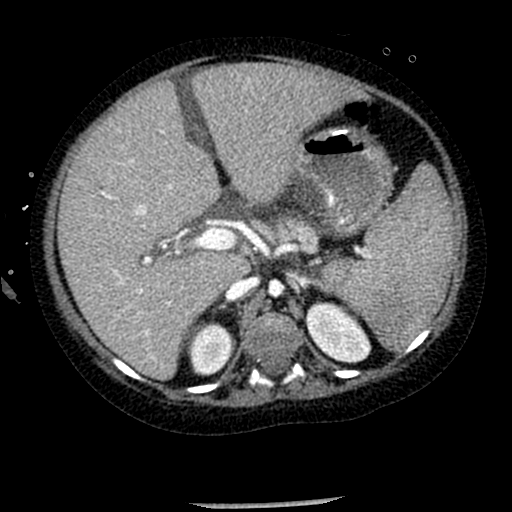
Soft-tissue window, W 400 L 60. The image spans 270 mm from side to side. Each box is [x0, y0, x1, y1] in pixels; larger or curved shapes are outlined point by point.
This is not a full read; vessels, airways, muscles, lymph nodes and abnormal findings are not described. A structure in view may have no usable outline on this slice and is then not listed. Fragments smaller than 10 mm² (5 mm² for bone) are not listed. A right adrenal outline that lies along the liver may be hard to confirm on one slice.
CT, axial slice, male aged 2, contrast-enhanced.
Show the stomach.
Outline 346,124 365,129 383,147 393,169 393,188 385,208 365,230 353,237 338,237 329,231 326,224 324,193 294,167 294,158 296,146 313,133.
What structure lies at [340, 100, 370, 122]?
Large intestine.
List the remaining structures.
Liver: outline 160,80 170,81 183,137 188,145 209,158 219,194 176,229 155,236 151,245 135,256 135,261 141,268 151,269 157,263 176,261 198,253 215,253 239,258 249,265 247,272 232,281 191,320 177,344 175,371 167,379 157,379 137,370 99,338 71,289 58,239 62,192 77,154 107,118; outline 246,62 293,66 343,82 368,95 341,103 305,129 295,144 289,173 276,195 263,204 253,202 232,186 230,173 218,155 191,82 192,77 203,70
Right kidney: [189, 324, 232, 376]
Right adrenal gland: [211, 302, 225, 319]
Spinal canal: [259, 349, 290, 374]
Pancreas: [275, 218, 317, 253]
Left adrenal gland: [286, 272, 321, 287]
Left kidney: outline 318,302 329,302 341,306 361,326 371,347 368,356 364,360 356,362 336,360 324,353 314,342 307,326 307,311 311,305
Spleen: outline 422,161 427,161 435,169 449,199 453,222 451,274 443,301 432,320 406,347 392,350 382,343 357,309 323,287 320,271 325,264 337,258 363,258 364,239 369,227 400,195
Bones: [114, 360, 139, 378]; [188, 384, 216, 392]; [250, 370, 270, 384]; [285, 364, 303, 381]; [335, 370, 358, 377]; [407, 331, 427, 351]
Skin surface: outline 228,36 295,38 338,48 377,64 407,85 434,112 457,145 473,178 485,228 486,273 471,331 454,359 430,383 408,397 367,415 345,421 280,425 217,436 187,435 158,429 124,413 84,380 59,346 40,309 30,268 30,214 40,175 62,135 102,89 143,59 183,42